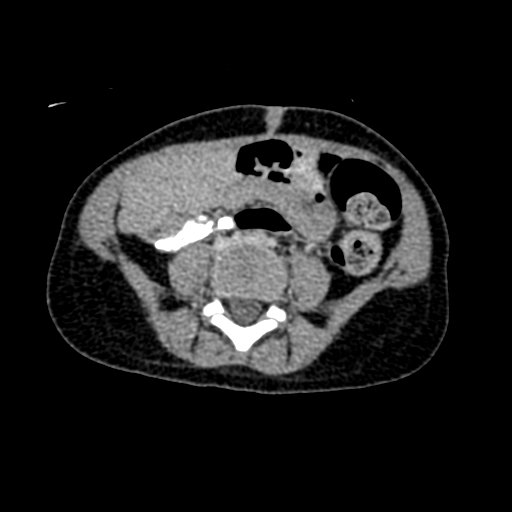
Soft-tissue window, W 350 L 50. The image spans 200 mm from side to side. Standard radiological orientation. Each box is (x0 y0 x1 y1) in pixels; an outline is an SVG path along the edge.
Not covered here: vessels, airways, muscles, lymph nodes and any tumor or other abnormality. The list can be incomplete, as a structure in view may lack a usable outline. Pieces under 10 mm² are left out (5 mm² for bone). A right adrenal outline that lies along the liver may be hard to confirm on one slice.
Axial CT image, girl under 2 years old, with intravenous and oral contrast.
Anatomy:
The small intestine is at outline M268 137L340 154L341 157L328 171L324 188L296 187L277 203L242 205L231 214L230 229L214 231L176 251L156 249L150 242L118 229L116 214L122 191L130 175L141 164L167 156L238 146Z; 22.4 cm². Large intestine at outline M347 157L365 158L383 167L396 180L403 199L399 220L379 232L381 257L370 272L352 275L330 259L328 247L332 240L353 227L339 213L331 235L324 242L312 241L295 232L279 235L235 227L232 217L244 207H275L299 189L324 192L332 168Z; 15.3 cm². Bones: outline M216 300L220 303L223 309L222 315L234 324L243 328L268 319L267 312L272 306L283 311L285 318L281 321L277 320V325L275 327L263 333L246 350L242 351L237 349L228 335L211 321L212 316H208L204 313V308Z. Skin surface at outline M239 104L315 107L352 117L390 142L432 190L443 213L449 238V315L439 347L415 372L387 383L348 390L300 394L243 392L177 383L108 367L80 354L58 332L48 310L46 280L64 212L78 186L101 163L149 132L198 112Z.